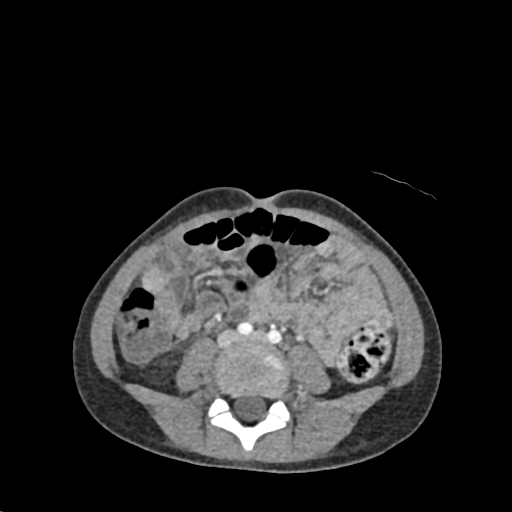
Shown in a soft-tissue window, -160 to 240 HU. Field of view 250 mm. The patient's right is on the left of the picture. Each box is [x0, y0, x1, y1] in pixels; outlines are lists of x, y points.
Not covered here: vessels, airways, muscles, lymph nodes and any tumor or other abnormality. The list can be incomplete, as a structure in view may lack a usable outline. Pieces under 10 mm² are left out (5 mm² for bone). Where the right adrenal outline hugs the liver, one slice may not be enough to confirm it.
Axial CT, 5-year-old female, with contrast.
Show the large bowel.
Outline 136,286 143,286 155,294 157,309 167,318 171,334 169,348 142,363 130,363 126,360 120,348 117,334 118,308 126,294; [232, 279, 249, 293]; [245, 242, 278, 278]; [337, 320, 390, 382].
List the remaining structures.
Small bowel: outline 254,206 307,218 352,243 379,283 391,315 391,326 384,327 374,318 359,323 341,346 333,367 326,364 309,340 279,320 235,322 225,314 217,313 197,332 185,338 176,336 168,316 160,311 157,294 142,281 147,262 184,230 with a hole 260,240 270,241 280,255 275,273 260,280 249,273 244,263 245,252 with a hole 238,276 246,278 252,286 243,295 237,295 230,287
Bone: outline 217,399 223,400 227,404 228,408 226,410 244,428 253,428 262,422 270,412 269,410 272,405 279,401 284,405 289,417 283,427 267,431 259,435 254,441 251,449 247,450 244,448 236,434 223,427 214,425 211,422 213,417 209,415 209,411 212,404
Body surface (skin): outline 214,187 237,188 259,197 288,190 324,194 360,216 405,261 431,303 441,338 441,374 437,392 427,415 407,438 375,457 351,465 320,471 272,473 197,465 158,455 114,435 91,415 78,392 72,364 74,333 89,292 120,252 159,217 188,196